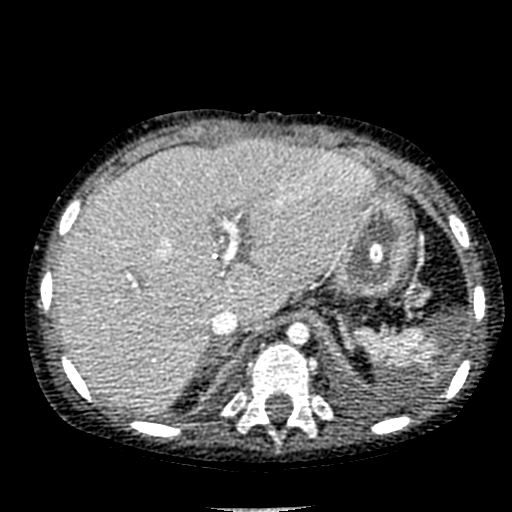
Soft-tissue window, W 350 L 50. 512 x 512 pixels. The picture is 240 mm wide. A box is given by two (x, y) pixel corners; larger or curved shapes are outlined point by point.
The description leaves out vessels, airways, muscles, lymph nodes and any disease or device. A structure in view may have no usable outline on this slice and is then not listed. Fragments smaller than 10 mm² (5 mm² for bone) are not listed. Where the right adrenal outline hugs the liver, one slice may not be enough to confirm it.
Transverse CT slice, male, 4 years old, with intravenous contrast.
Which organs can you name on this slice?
Liver, spinal canal, stomach, left adrenal gland, spleen and pancreas.
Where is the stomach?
Outline (381, 189) (391, 190) (401, 196) (413, 215) (415, 239) (409, 265) (402, 279) (386, 293) (349, 296) (335, 288) (336, 271) (364, 208).
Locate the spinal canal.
At (266, 396)-(290, 421).
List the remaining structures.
Liver: outline (242, 139) (334, 152) (364, 166) (373, 176) (373, 187) (333, 263) (322, 275) (290, 293) (280, 307) (265, 317) (247, 319) (228, 312) (218, 313) (210, 323) (207, 344) (197, 366) (179, 395) (167, 407) (156, 411) (121, 407) (86, 379) (62, 336) (56, 292) (68, 240) (92, 201) (133, 166) (177, 146) (211, 147)
Left adrenal gland: (336, 313)-(353, 351)
Spleen: outline (447, 306) (464, 307) (469, 314) (463, 344) (448, 372) (435, 383) (412, 394) (393, 396) (380, 393) (372, 380) (365, 347) (369, 336) (407, 330)
Pancreas: (409, 287)-(431, 306)
Bones: (41, 273)-(52, 307); (60, 202)-(79, 233); (62, 358)-(89, 399); (132, 422)-(178, 436); (223, 393)-(245, 415); outline (280, 344) (294, 349) (305, 361) (307, 401) (316, 429) (314, 437) (310, 437) (302, 427) (288, 424) (288, 419) (294, 409) (292, 397) (288, 393) (276, 391) (269, 394) (264, 401) (267, 422) (255, 423) (245, 432) (238, 429) (238, 424) (248, 404) (254, 398) (252, 391) (254, 366) (267, 349); (268, 430)-(279, 441); (312, 396)-(331, 418); (373, 417)-(408, 433); (447, 361)-(469, 397); (450, 216)-(468, 245); (474, 287)-(484, 318)
Skin surface: outline (194, 109) (317, 113) (354, 118) (409, 140) (452, 180) (476, 214) (492, 247) (502, 283) (504, 313) (479, 379) (449, 420) (408, 441) (356, 455) (293, 463) (228, 463) (185, 459) (129, 447) (84, 432) (69, 424) (53, 409) (32, 367) (24, 320) (27, 269) (44, 219) (78, 170) (114, 136) (154, 116)